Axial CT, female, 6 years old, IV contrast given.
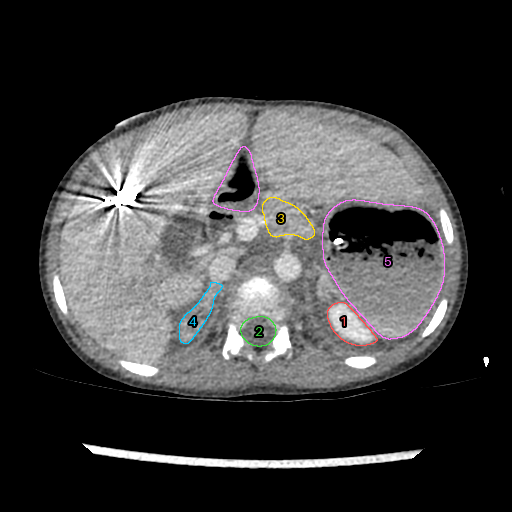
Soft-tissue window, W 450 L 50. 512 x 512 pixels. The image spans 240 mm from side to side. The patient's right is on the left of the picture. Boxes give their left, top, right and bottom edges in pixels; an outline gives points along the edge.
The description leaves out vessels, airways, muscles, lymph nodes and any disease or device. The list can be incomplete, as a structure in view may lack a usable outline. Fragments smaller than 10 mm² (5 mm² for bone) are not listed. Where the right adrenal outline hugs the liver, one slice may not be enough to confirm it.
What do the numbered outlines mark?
1: left kidney
2: vertebral canal
3: pancreas
4: right adrenal
5: stomach
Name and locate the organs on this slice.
Liver: outline (222, 109) (243, 112) (248, 121) (247, 131) (202, 212) (187, 209) (173, 212) (161, 226) (156, 245) (161, 261) (177, 273) (188, 272) (202, 257) (218, 248) (237, 246) (243, 250) (242, 254) (237, 259) (225, 253) (214, 256) (209, 262) (200, 296) (185, 307) (167, 312) (170, 342) (161, 359) (151, 363) (125, 359) (95, 341) (70, 306) (59, 270) (59, 244) (65, 220) (88, 177) (116, 149) (167, 124); outline (265, 109) (324, 120) (375, 140) (404, 162) (424, 189) (425, 204) (353, 197) (296, 200) (270, 191) (260, 178) (251, 144) (252, 128); area 85.1 cm². The gallbladder is at left=159, top=212, right=201, bottom=270; area 4.2 cm². Right adrenal at outline (210, 282) (219, 283) (222, 285) (222, 287) (214, 297) (211, 311) (202, 326) (188, 343) (183, 343) (179, 339) (179, 323) (184, 315) (199, 301) (209, 287); area 2.5 cm². The duodenum is at left=205, top=204, right=240, bottom=241; area 1.9 cm². Stomach: left=212, top=146, right=259, bottom=211; outline (352, 199) (419, 208) (429, 215) (439, 233) (444, 253) (441, 288) (421, 322) (402, 337) (388, 339) (378, 334) (347, 300) (325, 265) (322, 249) (324, 219) (334, 206); area 32.9 cm². Vertebral canal at left=240, top=316, right=276, bottom=346. Pancreas: left=262, top=197, right=314, bottom=239; area 3.4 cm². The left adrenal is at outline (316, 263) (318, 263) (327, 273) (337, 291) (343, 298) (342, 300) (339, 300) (333, 293) (331, 295) (331, 300) (329, 301) (325, 302) (317, 297) (316, 285) (321, 275) (315, 267); area 1.2 cm². Left kidney at left=327, top=302, right=377, bottom=345; area 3.0 cm². Bone at left=54, top=278, right=66, bottom=311; left=122, top=361, right=156, bottom=375; left=223, top=326, right=243, bottom=356; left=240, top=278, right=275, bottom=305; left=266, top=327, right=290, bottom=359; left=347, top=356, right=373, bottom=367; left=424, top=301, right=446, bottom=334; left=440, top=212, right=453, bottom=241. Body surface (skin): outline (204, 97) (308, 100) (346, 106) (393, 124) (424, 152) (453, 196) (467, 249) (467, 277) (461, 305) (449, 331) (427, 357) (389, 379) (356, 389) (215, 400) (185, 398) (112, 380) (88, 366) (71, 349) (48, 310) (39, 272) (42, 227) (54, 192) (73, 163) (122, 121) (168, 104).